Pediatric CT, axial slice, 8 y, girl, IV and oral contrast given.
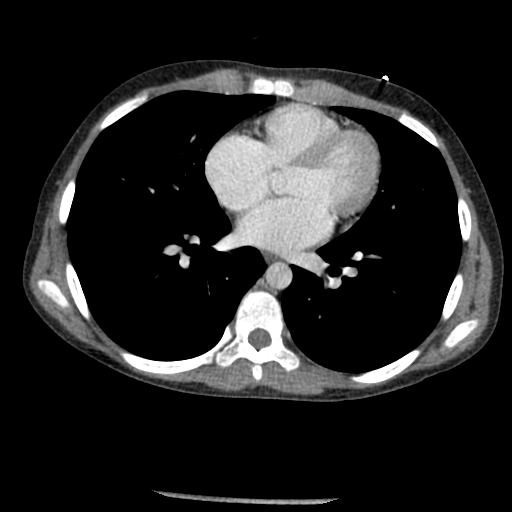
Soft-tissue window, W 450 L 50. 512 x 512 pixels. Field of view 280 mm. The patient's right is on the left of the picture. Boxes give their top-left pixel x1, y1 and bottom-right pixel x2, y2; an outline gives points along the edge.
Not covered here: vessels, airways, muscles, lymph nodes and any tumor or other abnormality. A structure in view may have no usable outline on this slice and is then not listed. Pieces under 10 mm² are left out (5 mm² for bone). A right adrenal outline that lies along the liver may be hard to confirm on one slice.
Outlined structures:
| Organ or tissue | Where |
|---|---|
| Spinal canal | x1=249 y1=329 x2=270 y2=348 |
| Right lung | outline [181, 91, 224, 96, 259, 94, 273, 98, 269, 104, 223, 133, 203, 160, 205, 180, 229, 221, 229, 230, 210, 247, 232, 255, 234, 250, 249, 246, 261, 255, 265, 268, 241, 296, 233, 316, 212, 347, 184, 359, 151, 359, 117, 343, 95, 319, 70, 257, 67, 224, 78, 173, 102, 131, 155, 98] with a hole [184, 233, 197, 234, 200, 245, 189, 244, 182, 236] with a hole [168, 243, 181, 245, 192, 257, 186, 270, 178, 265, 176, 256, 166, 256, 161, 252] |
| Left lung | outline [343, 108, 386, 116, 438, 151, 455, 191, 461, 237, 457, 268, 433, 328, 400, 357, 365, 371, 341, 371, 309, 357, 296, 344, 282, 309, 282, 296, 292, 283, 295, 266, 320, 279, 326, 293, 336, 290, 344, 277, 354, 278, 358, 274, 354, 265, 338, 265, 340, 271, 336, 275, 330, 274, 331, 264, 319, 250, 347, 232, 362, 217, 374, 197, 385, 191, 380, 186, 383, 166, 378, 141, 364, 124, 340, 112] with a hole [357, 249, 384, 257, 354, 262, 349, 257] |
| Heart | outline [281, 102, 310, 104, 341, 114, 372, 135, 380, 156, 375, 190, 357, 219, 329, 241, 293, 259, 247, 241, 224, 211, 205, 173, 209, 151, 225, 134, 248, 117] |
| Esophagus | x1=262 y1=251 x2=281 y2=263 |
| Bones | outline [40, 281, 48, 281, 53, 283, 65, 298, 67, 304, 62, 306, 50, 295, 47, 294, 44, 290, 45, 287, 43, 285, 40, 287, 38, 284]; outline [71, 182, 74, 185, 73, 196, 67, 216, 64, 221, 61, 221, 59, 218, 59, 208, 61, 199, 65, 189]; outline [69, 265, 75, 272, 79, 282, 81, 291, 85, 299, 87, 315, 84, 315, 79, 310, 70, 291, 66, 275, 66, 268]; outline [136, 97, 144, 97, 145, 99, 136, 107, 134, 107, 113, 122, 104, 127, 101, 126, 103, 121, 109, 114, 129, 100]; outline [226, 328, 229, 329, 230, 337, 212, 354, 211, 360, 209, 362, 202, 363, 194, 368, 185, 371, 171, 374, 149, 372, 133, 366, 125, 358, 126, 354, 156, 362, 175, 362, 195, 358, 205, 354, 214, 348, 221, 340]; outline [255, 292, 265, 292, 272, 296, 277, 303, 282, 323, 279, 336, 282, 345, 296, 358, 298, 362, 296, 367, 287, 370, 275, 360, 258, 363, 246, 357, 237, 357, 228, 365, 221, 365, 216, 360, 217, 354, 229, 346, 237, 336, 236, 322, 243, 300, 250, 293] with a hole [256, 329, 267, 331, 272, 338, 271, 344, 259, 351, 247, 341, 249, 334]; x1=252 y1=365 x2=261 y2=379; x1=253 y1=79 x2=293 y2=95; outline [414, 351, 417, 352, 417, 355, 414, 359, 401, 371, 387, 379, 372, 383, 359, 382, 354, 379, 391, 364]; outline [403, 114, 419, 122, 427, 128, 434, 136, 437, 144, 435, 145, 431, 143, 416, 131, 400, 121, 400, 118]; outline [457, 276, 460, 276, 462, 280, 461, 292, 453, 311, 448, 317, 445, 317, 444, 304, 450, 288]; outline [472, 320, 476, 321, 476, 324, 464, 337, 450, 347, 446, 345, 446, 340, 458, 325]; x1=458 y1=200 x2=471 y2=239 |
| Skin surface | outline [210, 59, 274, 67, 332, 68, 363, 74, 406, 88, 437, 110, 462, 143, 479, 175, 501, 242, 503, 281, 499, 314, 490, 337, 475, 354, 450, 369, 407, 387, 359, 399, 295, 401, 215, 397, 165, 389, 129, 377, 79, 351, 43, 321, 26, 295, 23, 265, 38, 199, 58, 156, 91, 110, 126, 80, 159, 66] |